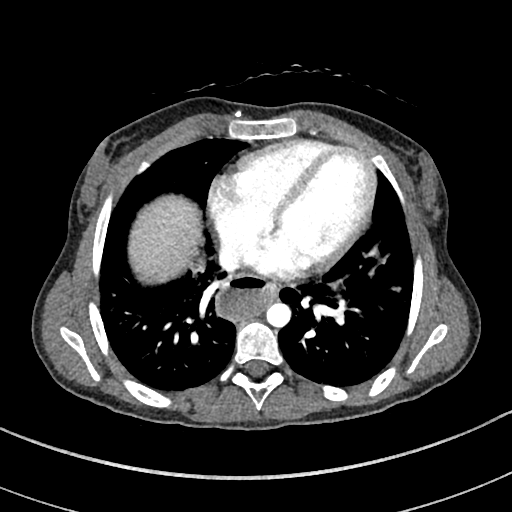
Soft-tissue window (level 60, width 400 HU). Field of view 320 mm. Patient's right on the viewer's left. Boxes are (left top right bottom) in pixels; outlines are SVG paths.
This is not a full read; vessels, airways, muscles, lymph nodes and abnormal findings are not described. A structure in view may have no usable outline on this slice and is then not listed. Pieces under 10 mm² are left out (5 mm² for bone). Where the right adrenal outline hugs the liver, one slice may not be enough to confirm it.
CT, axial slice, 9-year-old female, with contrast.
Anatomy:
[{"structure": "spinal canal", "location": ["(247 360 266 377)"]},
{"structure": "right lung", "location": ["outline M214 139L235 140L244 145L212 177L202 203L177 189L161 191L143 201L127 224L125 263L131 279L140 290L165 288L182 279L194 280L196 286H203L195 315L185 311L175 314L182 317L171 336L173 353L180 340V328L186 327L189 333L188 348L201 345L197 330L200 326L211 329L208 319L212 316L230 322L235 329L233 350L223 368H216L219 371L216 375L198 385L185 386L182 382L177 387L172 385L161 389L128 370L106 332V324L114 321L102 316L105 294L100 290L108 225L120 199L137 176L173 150Z with a hole M125 309L143 316L140 324L132 330L130 328L138 319L126 316L123 313Z with a hole M170 319L174 325L161 333L159 329Z with a hole M160 333L164 336V343L156 355L153 348Z with a hole M213 339L228 344L217 346L211 342Z", "(207 264 213 270)"], "area": "59.5 cm²"},
{"structure": "left lung", "location": ["outline M381 176L397 197L411 251V296L405 328L391 358L370 377L348 385L323 379L314 381L292 368L280 346L278 334L298 316L292 305L280 298V293L285 288L293 289L301 297L299 305L304 310L309 309L316 322L314 325L310 323L297 341L306 355V342L316 337V329L322 321L327 323L332 319L341 327L349 319V312H354L356 318L365 319L363 310L350 305L352 299L345 297L343 291H346L345 282L356 273L353 269L361 270L363 261H374L365 273L370 281L378 268L386 264L392 253L382 252L380 238L366 249L360 248V260L340 277L330 281H323L322 277L373 227L372 214Z with a hole M392 284L400 285L402 291L396 294L387 290Z", "outline M318 284H322L327 287L329 291L332 293H326L322 295L325 298H328L333 301V305H329L327 303H320L315 300L313 295L309 293H303L301 289L303 286H316Z"], "area": "50.8 cm²"},
{"structure": "heart", "location": ["outline M299 139L341 142L358 149L368 158L374 171L375 193L367 224L332 265L308 278L281 281L260 273L226 269L220 263L219 240L208 214V191L212 182L257 150Z"], "area": "73.5 cm²"},
{"structure": "esophagus", "location": ["(215 276 276 320)"], "area": "8.5 cm²"},
{"structure": "right breast", "location": ["outline M124 137H128L129 140L119 143L113 150L111 155L112 165L101 187L95 204L84 222L80 223L77 212V202L84 184L88 164L96 151L107 138L116 140Z"], "area": "6.3 cm²"},
{"structure": "left breast", "location": ["outline M391 141L411 150L423 151L431 160L437 174L442 198V215L435 225L428 226L422 220L417 202V188L414 175L410 166L395 154L390 144Z"], "area": "7.7 cm²"},
{"structure": "liver", "location": ["outline M166 195L183 196L197 206L203 220V238L197 253L184 270L163 282L145 284L130 263L129 235L142 210L152 200Z"], "area": "20.4 cm²"},
{"structure": "bones", "location": ["outline M63 327L74 332L81 338L86 355L99 376L98 380L92 377L86 363L80 354L63 338L60 332V329Z", "outline M91 303L96 307L103 324L107 340L106 354L101 350L98 345L92 329L89 315V306Z", "outline M109 197L111 199L109 218L105 230V237L101 251L99 267L96 274L93 269L92 260L94 235L100 212L106 200Z", "outline M127 380L141 384L157 392L168 399L170 402L166 406L158 407L140 401L126 387L124 383Z", "(139 162 148 171)", "(221 368 231 380)", "(230 118 295 139)", "outline M276 372L283 379L267 394L263 399L259 409L256 407V404L246 390L232 380L236 374L240 373L243 374L250 382L260 384Z", "(235 322 281 364)", "(323 386 347 401)", "outline M390 368L394 369V375L389 383L379 393L373 396L370 395V390L377 377Z", "outline M378 155L382 157L393 176L401 192L403 200L401 199L390 180L372 161V158Z", "outline M418 259L420 260L422 268V294L414 326L411 332L408 333L410 307L414 286V269L416 261Z", "outline M440 324H444L447 327L445 335L439 342L430 346L422 354L413 370L409 373L408 370L412 362L425 345L432 332Z"]},
{"structure": "skin surface", "location": ["outline M194 95H212L261 106L299 102L335 104L384 122L427 152L439 172L447 196L449 254L475 300L480 317L475 350L455 377L420 398L373 417L246 433L150 423L119 415L70 393L51 376L34 346L32 315L38 294L64 244L70 201L82 170L101 142L114 131Z"]}]